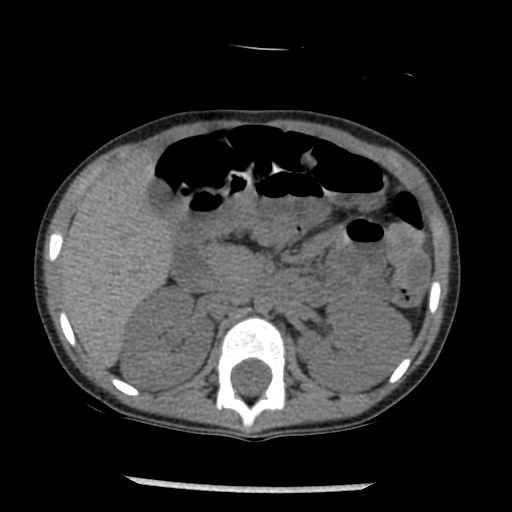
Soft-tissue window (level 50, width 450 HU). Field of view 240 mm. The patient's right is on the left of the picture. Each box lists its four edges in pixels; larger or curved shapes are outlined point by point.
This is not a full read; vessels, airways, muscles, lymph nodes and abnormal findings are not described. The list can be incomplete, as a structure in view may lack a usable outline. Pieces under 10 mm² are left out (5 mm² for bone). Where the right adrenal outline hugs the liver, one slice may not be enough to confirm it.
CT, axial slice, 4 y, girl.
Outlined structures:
The spinal canal is at outline (249, 356) (254, 356) (261, 359) (267, 364) (271, 372) (271, 378) (266, 388) (261, 393) (253, 396) (246, 396) (238, 393) (234, 389) (231, 380) (231, 372) (234, 367) (241, 360). Liver: outline (151, 148) (158, 151) (144, 183) (143, 200) (148, 212) (165, 228) (170, 238) (167, 273) (158, 286) (133, 306) (125, 321) (116, 359) (103, 367) (84, 348) (68, 314) (62, 291) (62, 255) (72, 222) (92, 185) (119, 162); about 32.3 cm² on this slice. Gallbladder at outline (149, 179) (154, 179) (159, 182) (177, 199) (181, 212) (178, 220) (174, 225) (167, 226) (162, 223) (149, 208) (145, 198) (145, 187); about 2.5 cm² on this slice. Pancreas: outline (214, 244) (238, 245) (247, 249) (263, 260) (262, 273) (258, 277) (251, 279) (237, 279) (220, 275) (210, 256) (210, 248); about 3.3 cm² on this slice. Duodenum at outline (182, 241) (193, 242) (205, 248) (211, 266) (218, 276) (239, 281) (253, 281) (266, 277) (276, 278) (285, 283) (287, 287) (285, 296) (273, 297) (257, 294) (237, 286) (207, 292) (198, 292) (187, 287) (171, 274) (174, 244); about 6.0 cm² on this slice. Small intestine: outline (261, 160) (272, 160) (285, 172) (310, 176) (327, 193) (365, 195) (384, 192) (383, 206) (369, 214) (384, 223) (401, 222) (428, 239) (432, 269) (421, 300) (416, 300) (408, 268) (399, 263) (390, 273) (388, 300) (361, 292) (344, 292) (320, 305) (312, 305) (290, 294) (290, 284) (278, 271) (273, 247) (262, 245) (241, 230) (229, 237) (205, 240) (196, 229) (189, 211) (193, 195) (199, 191) (225, 192) (232, 176) (247, 175) (251, 167); about 42.6 cm² on this slice. Large intestine: outline (249, 123) (298, 130) (335, 142) (375, 163) (385, 176) (385, 184) (372, 192) (330, 191) (305, 171) (285, 169) (273, 157) (261, 157) (244, 174) (232, 173) (227, 186) (221, 191) (194, 191) (186, 210) (194, 232) (202, 240) (173, 239) (171, 231) (182, 218) (183, 207) (179, 190) (171, 190) (153, 174) (160, 151) (186, 136) (211, 133) (231, 149) (233, 169) (236, 152) (225, 133) (232, 127); outline (399, 266) (403, 267) (405, 270) (409, 291) (416, 304) (416, 306) (413, 308) (401, 307) (393, 301) (393, 273) (394, 270); outline (401, 190) (410, 191) (416, 198) (421, 210) (423, 222) (423, 228) (421, 230) (408, 223) (397, 214) (395, 207) (395, 195); about 26.6 cm² on this slice. Right kidney at outline (171, 285) (185, 289) (192, 296) (194, 307) (214, 324) (213, 341) (203, 363) (190, 378) (163, 389) (143, 390) (130, 384) (120, 369) (124, 333) (135, 308) (154, 292); about 16.2 cm² on this slice. The left kidney is at outline (349, 294) (383, 302) (405, 318) (412, 328) (411, 343) (401, 362) (379, 383) (362, 391) (331, 389) (316, 382) (307, 371) (297, 346) (299, 334) (324, 329) (327, 324) (326, 307); about 17.7 cm² on this slice. Skeleton at left=50, top=234, right=62, bottom=259; left=60, top=314, right=74, bottom=344; left=113, top=380, right=137, bottom=395; outline (254, 318) (270, 324) (281, 338) (283, 406) (279, 409) (261, 410) (247, 425) (236, 410) (217, 406) (220, 390) (218, 366) (224, 339) (229, 331) (240, 322) with a hole (247, 357) (263, 360) (272, 372) (272, 380) (266, 391) (267, 398) (258, 402) (251, 410) (233, 396) (230, 383) (231, 368); left=390, top=360, right=409, bottom=381; left=430, top=282, right=439, bottom=311. The outer skin contour is at outline (196, 110) (248, 113) (305, 110) (344, 118) (398, 142) (425, 165) (443, 191) (455, 221) (461, 268) (459, 295) (451, 327) (427, 374) (402, 399) (364, 425) (344, 431) (261, 441) (168, 429) (135, 421) (103, 405) (89, 395) (58, 360) (42, 324) (34, 293) (34, 251) (50, 199) (83, 160) (113, 138) (158, 118).